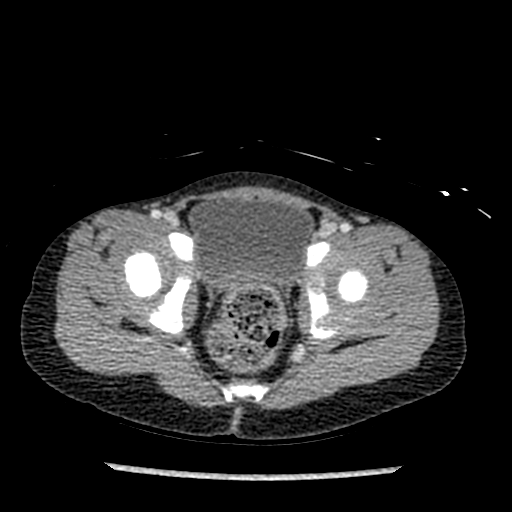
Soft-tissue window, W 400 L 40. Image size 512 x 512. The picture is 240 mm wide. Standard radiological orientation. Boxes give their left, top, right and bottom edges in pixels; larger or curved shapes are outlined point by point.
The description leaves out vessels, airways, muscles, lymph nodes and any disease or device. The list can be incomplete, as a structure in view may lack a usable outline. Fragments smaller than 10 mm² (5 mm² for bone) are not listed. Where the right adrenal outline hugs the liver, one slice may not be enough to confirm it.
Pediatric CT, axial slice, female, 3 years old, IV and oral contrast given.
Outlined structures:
- Head of the right femur: left=125, top=252, right=160, bottom=296; area 2.7 cm²
- Bladder: outline (240, 197) (262, 197) (292, 203) (313, 219) (303, 264) (289, 281) (279, 281) (249, 269) (215, 267) (199, 270) (189, 220) (191, 208) (203, 200); area 18.3 cm²
- Rectum: outline (250, 279) (266, 280) (285, 293) (292, 313) (292, 329) (282, 353) (271, 365) (255, 373) (234, 374) (212, 359) (204, 344) (203, 332) (215, 315) (224, 293) (233, 285); area 14.3 cm²
- Head of the left femur: left=340, top=272, right=365, bottom=298; area 1.2 cm²
- Remaining bones: outline (178, 278) (180, 278) (182, 282) (187, 279) (190, 282) (182, 302) (180, 314) (182, 317) (181, 322) (183, 325) (178, 332) (172, 333) (157, 327) (149, 320) (150, 315) (153, 314) (155, 311) (157, 312) (159, 310) (158, 307) (164, 302) (164, 297) (172, 289); left=169, top=232, right=192, bottom=260; left=224, top=392, right=230, bottom=399; left=231, top=385, right=267, bottom=399; left=307, top=242, right=328, bottom=266; left=309, top=292, right=327, bottom=321; left=310, top=326, right=332, bottom=338
- Body surface (skin): outline (233, 171) (263, 172) (301, 182) (400, 225) (430, 248) (452, 275) (463, 306) (465, 354) (451, 381) (423, 399) (360, 423) (319, 435) (277, 440) (205, 437) (165, 431) (101, 411) (60, 393) (46, 383) (26, 360) (20, 324) (35, 269) (51, 242) (70, 225) (102, 208) (157, 196) (208, 176)